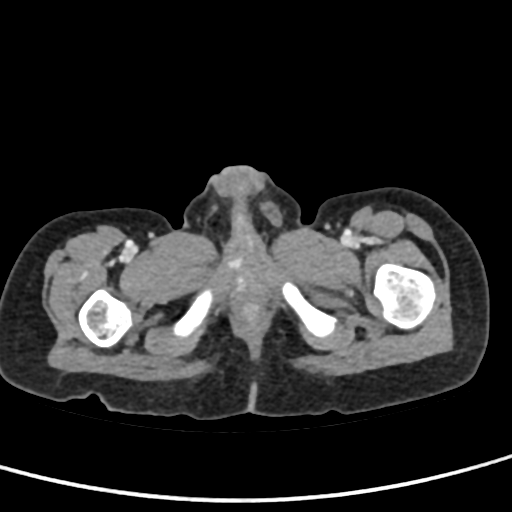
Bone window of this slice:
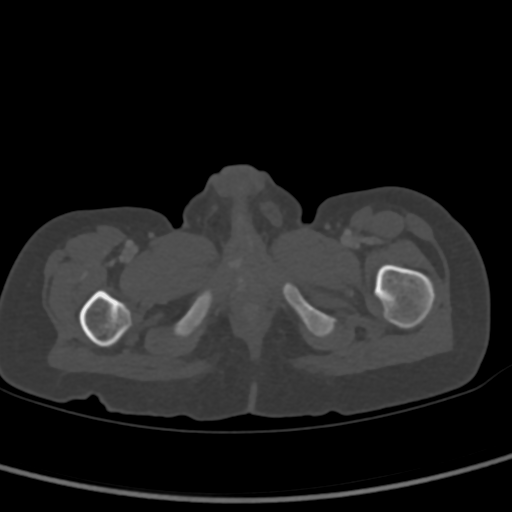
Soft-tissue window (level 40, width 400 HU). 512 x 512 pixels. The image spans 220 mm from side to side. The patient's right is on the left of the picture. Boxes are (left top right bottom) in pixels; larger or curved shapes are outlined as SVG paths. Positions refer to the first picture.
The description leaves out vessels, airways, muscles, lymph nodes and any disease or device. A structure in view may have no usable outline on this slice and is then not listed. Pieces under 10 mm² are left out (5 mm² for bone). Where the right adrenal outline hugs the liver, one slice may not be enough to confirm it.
Transverse CT slice, 3 y, male, contrast given.
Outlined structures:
| Organ or tissue | Where |
|---|---|
| Rectum | (242 301 259 318) |
| Right proximal femur | outline M97 290H104L121 302L128 308L131 315L132 324L121 337L110 346H100L92 342L83 332L78 319L82 306Z; about 4.0 cm² on this slice |
| Left proximal femur | outline M385 264L420 272L427 276L432 284L434 298L431 307L426 316L413 327H399L383 316V304L373 291L377 271Z; about 5.4 cm² on this slice |
| Other bones | outline M206 291H209L211 295V300L205 315L201 321L187 335L183 336L176 334L174 330L176 324L187 313L196 299Z; outline M286 283H290L294 286L301 296L315 309L335 319L333 329L328 334L318 336L308 329L299 314L289 303L283 293V287Z |
| Outer skin contour | outline M235 166L262 172L307 209L316 208L343 194L387 187L419 193L442 207L472 240L487 279V344L471 378L459 387L432 397L362 413L300 417L237 416L218 420L123 414L91 400L46 399L1 381V282L39 229L65 214L106 208H140L174 217L212 177Z |